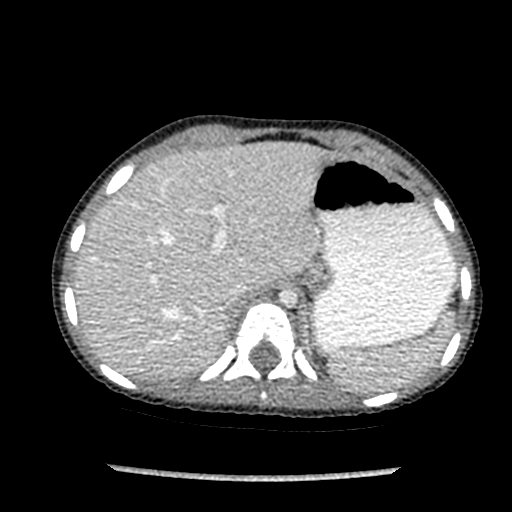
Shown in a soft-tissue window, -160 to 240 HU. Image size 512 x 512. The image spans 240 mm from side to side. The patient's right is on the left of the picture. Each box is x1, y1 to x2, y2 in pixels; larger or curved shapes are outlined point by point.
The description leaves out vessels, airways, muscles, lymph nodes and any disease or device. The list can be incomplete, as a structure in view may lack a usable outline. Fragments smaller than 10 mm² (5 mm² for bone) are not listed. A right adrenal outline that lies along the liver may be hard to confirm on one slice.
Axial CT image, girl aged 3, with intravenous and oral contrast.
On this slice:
[{"structure": "liver", "location": ["outline [266, 141, 295, 142, 321, 150, 321, 156, 313, 162, 307, 178, 307, 202, 315, 232, 315, 251, 311, 260, 299, 270, 254, 289, 240, 301, 221, 349, 206, 370, 180, 378, 151, 380, 130, 377, 108, 366, 88, 345, 73, 293, 80, 248, 95, 214, 130, 177, 159, 156, 189, 148]"], "area": "about 91.4 cm² on this slice"},
{"structure": "spinal canal", "location": ["x1=248 y1=341 x2=281 y2=374"]},
{"structure": "stomach", "location": ["outline [348, 154, 387, 166, 423, 194, 457, 255, 458, 273, 445, 310, 427, 333, 384, 345, 335, 347, 320, 352, 313, 345, 308, 317, 322, 282, 311, 182, 314, 168, 322, 158]"], "area": "about 50.2 cm² on this slice"},
{"structure": "spleen", "location": ["outline [451, 309, 454, 319, 447, 344, 430, 368, 409, 383, 386, 391, 360, 391, 342, 386, 328, 373, 331, 353, 378, 349, 424, 338, 439, 326]"], "area": "about 10.5 cm² on this slice"},
{"structure": "skeleton", "location": ["x1=65 y1=288 x2=77 y2=324", "x1=71 y1=225 x2=85 y2=250", "x1=101 y1=365 x2=134 y2=388", "x1=106 y1=166 x2=132 y2=193", "x1=201 y1=346 x2=235 y2=380", "outline [263, 303, 273, 304, 285, 313, 293, 338, 294, 346, 291, 359, 295, 371, 288, 377, 270, 378, 268, 376, 281, 361, 281, 354, 269, 339, 263, 337, 252, 347, 247, 358, 259, 376, 256, 378, 251, 375, 241, 375, 232, 379, 224, 379, 224, 375, 238, 358, 239, 351, 235, 342, 247, 313, 251, 307]", "x1=294 y1=349 x2=315 y2=379", "x1=364 y1=392 x2=396 y2=406", "x1=434 y1=199 x2=453 y2=230", "x1=441 y1=334 x2=460 y2=365", "x1=460 y1=268 x2=471 y2=298"]},
{"structure": "outer skin contour", "location": ["outline [206, 114, 323, 119, 358, 124, 393, 140, 429, 170, 450, 197, 467, 228, 478, 259, 482, 289, 481, 315, 475, 337, 449, 379, 427, 395, 388, 411, 349, 417, 298, 419, 206, 413, 143, 403, 111, 390, 82, 367, 62, 336, 52, 299, 52, 261, 64, 224, 91, 183, 124, 151, 171, 122]"]}]